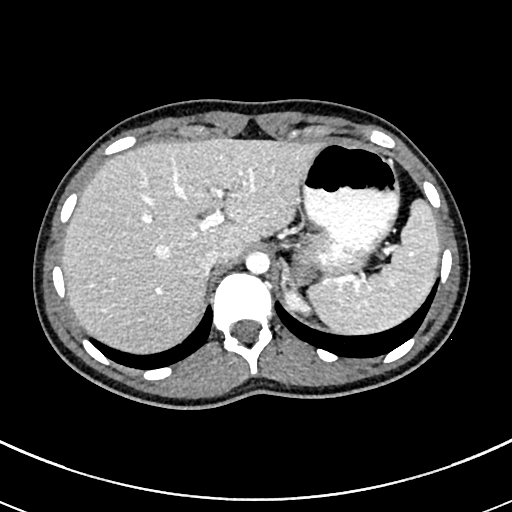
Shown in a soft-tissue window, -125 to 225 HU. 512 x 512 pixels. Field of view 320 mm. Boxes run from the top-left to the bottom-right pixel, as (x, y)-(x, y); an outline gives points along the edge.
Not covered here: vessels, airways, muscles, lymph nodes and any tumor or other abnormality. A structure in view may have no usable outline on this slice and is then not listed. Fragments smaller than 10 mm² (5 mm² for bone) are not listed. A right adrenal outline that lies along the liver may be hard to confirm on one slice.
Axial CT, 16-year-old female, contrast given.
Anatomy:
Spinal canal at outline (243, 319) (256, 320) (260, 323) (261, 326) (258, 332) (258, 337) (255, 341) (247, 343) (241, 342) (237, 338) (232, 336) (230, 333) (230, 324). Right lung: outline (208, 310) (211, 313) (211, 323) (205, 340) (196, 349) (184, 357) (167, 365) (147, 369) (132, 367) (111, 359) (96, 346) (96, 343) (99, 343) (112, 350) (133, 356) (150, 356) (152, 354) (159, 354) (180, 346) (198, 327). Left lung: outline (430, 295) (432, 297) (427, 311) (414, 333) (389, 351) (369, 357) (339, 355) (318, 347) (291, 331) (277, 311) (279, 305) (300, 323) (325, 334) (369, 336) (390, 330) (406, 321) (418, 311). The liver is at outline (202, 140) (321, 142) (323, 145) (303, 173) (291, 220) (243, 253) (212, 265) (199, 316) (180, 341) (151, 353) (133, 353) (112, 347) (80, 325) (70, 304) (63, 271) (64, 244) (70, 220) (89, 182) (116, 156) (146, 146). Spleen: outline (418, 198) (429, 205) (438, 240) (437, 272) (422, 303) (404, 320) (381, 331) (344, 334) (329, 328) (312, 306) (307, 295) (308, 287) (324, 282) (357, 284) (378, 273) (400, 247) (401, 231) (410, 215) (410, 204). Stomach: outline (328, 143) (366, 148) (387, 159) (395, 168) (399, 181) (399, 209) (390, 232) (362, 269) (297, 286) (292, 258) (307, 231) (300, 187) (309, 164). Left adrenal gland at outline (279, 257) (285, 260) (291, 270) (294, 288) (291, 287) (287, 282) (285, 283) (285, 288) (281, 284) (281, 261). Left kidney: outline (289, 290) (294, 290) (304, 297) (313, 312) (312, 315) (309, 317) (304, 317) (298, 315) (291, 310) (286, 304) (284, 298) (284, 294). Bones at outline (55, 267) (58, 267) (62, 273) (64, 283) (63, 296) (59, 295) (53, 282) (52, 272); outline (72, 194) (75, 194) (76, 196) (76, 203) (70, 216) (65, 221) (62, 221) (60, 217) (61, 209) (65, 201); outline (84, 340) (87, 340) (97, 349) (108, 362) (106, 364) (102, 363) (91, 356) (84, 347); outline (127, 137) (132, 137) (135, 140) (132, 145) (125, 149) (110, 154) (107, 154) (105, 152) (111, 144) (122, 138); outline (166, 367) (169, 368) (171, 372) (164, 378) (157, 380) (149, 380) (144, 377) (144, 374) (147, 371); outline (232, 274) (254, 276) (265, 284) (270, 296) (270, 313) (266, 319) (271, 338) (257, 357) (255, 373) (251, 372) (250, 365) (244, 357) (225, 348) (224, 332) (214, 323) (213, 300) (216, 290) (221, 281) with a hole (243, 318) (257, 320) (262, 324) (259, 339) (251, 349) (239, 346) (237, 340) (228, 331) (232, 322); (317, 349)-(336, 361); outline (374, 131) (381, 132) (391, 138) (394, 143) (393, 146) (386, 147) (372, 141) (370, 138); outline (411, 339) (414, 341) (407, 352) (393, 361) (384, 361) (386, 356) (390, 352); outline (425, 182) (430, 183) (435, 188) (438, 194) (440, 201) (437, 207) (432, 205) (424, 191) (423, 185); outline (446, 250) (448, 250) (451, 255) (451, 266) (447, 277) (443, 282) (441, 279) (441, 262) (443, 254). Skin surface at outline (209, 98) (244, 102) (299, 98) (358, 108) (384, 119) (401, 131) (432, 164) (459, 210) (467, 236) (470, 272) (457, 322) (446, 340) (427, 360) (390, 383) (338, 397) (304, 399) (254, 395) (218, 407) (172, 409) (141, 403) (109, 391) (82, 376) (56, 352) (38, 318) (32, 268) (40, 226) (58, 184) (84, 152) (121, 121) (166, 104).